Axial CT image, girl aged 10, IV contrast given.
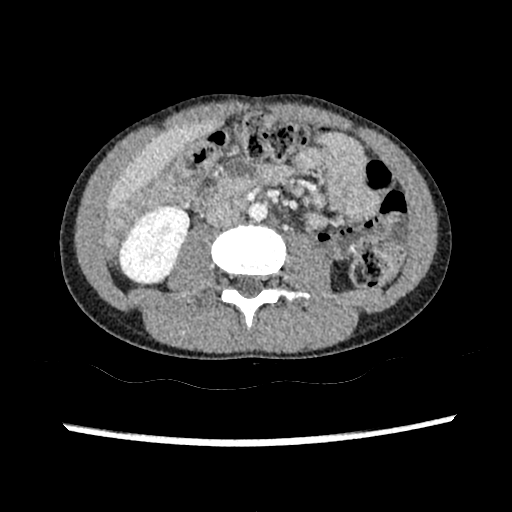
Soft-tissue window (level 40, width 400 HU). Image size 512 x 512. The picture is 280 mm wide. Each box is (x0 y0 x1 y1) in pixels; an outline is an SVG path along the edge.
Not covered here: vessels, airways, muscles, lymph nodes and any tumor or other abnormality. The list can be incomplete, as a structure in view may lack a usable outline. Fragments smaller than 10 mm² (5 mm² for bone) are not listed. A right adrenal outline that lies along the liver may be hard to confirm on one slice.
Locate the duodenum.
Outline M212 185L216 186L218 197L201 212L199 213L195 211L193 205L197 196L203 190Z; (232 198 249 210).
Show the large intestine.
Outline M258 109L307 124L311 128L309 142L283 162H261L246 157L240 144L233 140L188 208L166 203L142 213L125 233L117 261L108 263L102 245L107 214L142 189L182 148L216 126L233 127L242 114Z; (348 241 407 290).
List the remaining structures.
Liver: outline M203 120H217L218 122L181 147L154 176L127 199L112 209L108 207L110 190L116 178L146 145L173 126Z
Small intestine: outline M323 130L354 136L364 145L369 156L381 159L400 181L409 209L405 245L380 239L344 259H334L322 253L312 239V232L324 230L328 224L338 228L345 222L331 210L320 209L313 203V195L322 184L314 171L292 177L276 187L262 185L236 197L225 199L221 196L214 171L223 159L238 155L257 163L284 164Z
Right kidney: outline M160 206H175L183 210L189 218L188 228L169 273L159 281L140 283L128 277L122 269L119 260L120 249L132 226L144 214Z
Skeleton: outline M240 225L265 227L280 236L285 246V259L275 273L265 275L230 273L213 260L211 250L216 239L222 233Z; outline M225 289H234L243 297L249 299L255 297L260 292L267 289H273L278 291L283 290L287 292H293L295 294L300 292L302 294L306 293L309 296L306 297L303 295H298L289 299L285 295L280 294L277 300L273 303L265 302L259 305L254 312L251 325L248 326L245 320L244 313L240 308L234 303L225 302L221 298L222 292Z
Outer skin contour: outline M217 93L314 96L381 126L420 160L443 198L451 245L441 284L418 314L376 341L332 355L308 359H188L154 353L122 341L99 327L82 311L64 280L59 251L64 210L79 175L110 139L134 122L176 102Z